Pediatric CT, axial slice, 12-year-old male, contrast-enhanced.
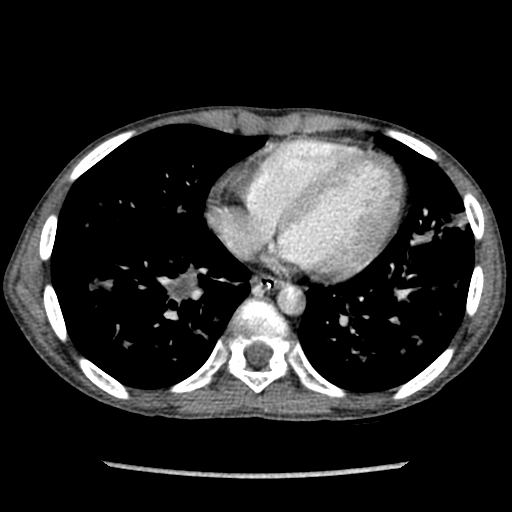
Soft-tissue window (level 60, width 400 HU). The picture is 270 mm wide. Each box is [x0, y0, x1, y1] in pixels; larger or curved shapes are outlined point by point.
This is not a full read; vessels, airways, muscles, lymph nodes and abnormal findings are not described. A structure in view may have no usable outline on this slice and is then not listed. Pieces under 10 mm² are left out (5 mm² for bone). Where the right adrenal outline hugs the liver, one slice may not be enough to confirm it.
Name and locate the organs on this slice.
Vertebral canal: outline 256,343 264,344 267,346 270,352 266,363 263,365 254,365 250,362 248,358 247,354 249,347
Right lung: outline 175,124 200,126 232,136 252,136 263,142 217,176 205,196 198,219 204,221 207,232 248,270 249,290 233,310 207,358 192,373 162,387 135,387 107,373 72,340 52,282 52,251 58,219 74,183 125,142 with a hole 179,203 188,210 185,214 175,213 with a hole 191,261 196,266 208,267 209,275 219,277 223,274 233,281 242,279 246,283 231,286 203,276 205,294 197,302 184,302 178,311 180,319 177,322 166,320 161,315 165,308 165,291 153,275 173,277 with a hole 96,275 101,279 115,277 114,290 89,292 87,281 with a hole 132,277 136,277 141,283 148,287 154,287 156,290 139,290 131,279 with a hole 190,315 193,327 199,327 212,336 208,342 191,332 187,326 with a hole 118,321 122,329 112,341 113,325 with a hole 122,339 135,343 126,350 119,344; [168, 301, 177, 308]
Left lung: outline 377,135 396,140 434,162 449,179 463,205 460,211 451,210 445,219 441,217 438,222 433,219 422,231 410,233 399,276 406,282 417,278 417,271 409,271 412,265 410,250 429,244 435,238 441,240 447,228 471,232 473,267 463,315 447,346 418,373 398,385 377,391 355,391 329,381 317,371 304,351 298,330 308,303 307,292 311,288 339,286 361,275 386,249 412,208 414,202 404,167 377,143 with a hole 423,205 430,211 420,226 417,220 with a hole 391,261 396,269 389,280 387,272 with a hole 395,285 421,285 422,288 410,295 412,303 408,304 397,302 391,295 with a hole 347,301 352,305 350,310 354,314 367,313 370,316 368,320 355,320 353,325 360,335 358,337 337,322 337,313 345,310 343,306 with a hole 391,315 400,318 401,329 386,319 with a hole 412,333 424,341 421,346 409,337 with a hole 350,346 368,355 363,364 349,352
Heart: outline 299,136 339,137 370,144 395,162 403,179 405,204 394,235 367,265 340,281 310,283 255,270 223,244 208,220 207,197 223,172 270,144
Esophagus: [257, 274, 277, 290]
Bone: outline 51,216 53,216 56,219 55,234 51,252 48,257 44,259 41,257 39,251 40,238 43,227 48,218; outline 47,286 51,287 53,290 63,318 65,327 65,337 63,339 60,338 55,332 46,313 44,305 44,292; outline 128,132 130,132 131,134 124,141 78,176 73,179 71,178 72,172 75,167 89,153 104,142; outline 83,359 87,360 117,381 123,387 127,394 127,397 122,398 112,395 95,384 84,373 81,367 80,361; outline 218,341 221,342 221,345 227,351 227,356 225,360 210,375 208,382 200,387 197,387 189,391 173,391 173,388 176,385 194,374 207,361; outline 253,300 273,308 285,324 281,339 288,342 288,348 291,350 298,344 312,368 338,388 342,395 330,396 309,388 288,360 286,352 283,355 286,363 284,373 258,392 230,371 231,343 240,336 249,340 252,336 259,336 262,333 259,330 260,323 250,326 248,321 240,315 243,306 with a hole 256,339 267,343 274,351 269,361 270,371 251,372 243,368 245,365 243,348; outline 390,132 398,132 405,134 420,141 425,144 435,154 435,158 428,157 418,152 399,139 392,136; outline 449,349 452,351 449,361 433,379 409,395 400,398 395,397 405,384 417,376 445,351; outline 468,194 470,194 476,200 482,210 484,225 483,233 479,238 476,237 467,218 464,198; outline 477,267 481,269 483,275 482,290 477,307 475,311 472,314 470,314 467,310 468,292 472,275 475,268
Body surface (skin): outline 227,105 309,107 374,118 432,142 452,157 478,185 499,229 509,275 507,294 497,324 482,349 434,395 399,411 350,421 151,417 116,409 82,393 54,372 25,338 1,296 1,273 30,214 65,167 90,144 126,126 195,108